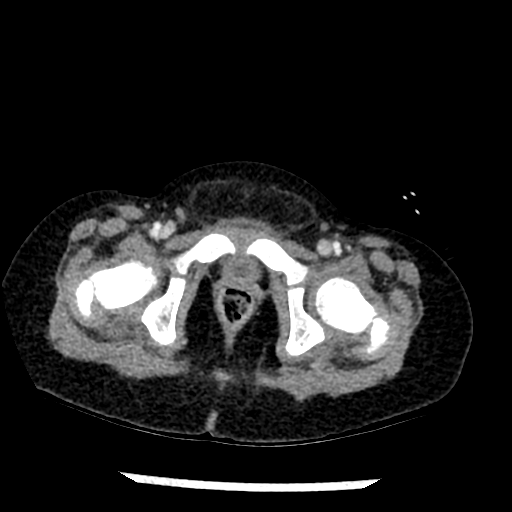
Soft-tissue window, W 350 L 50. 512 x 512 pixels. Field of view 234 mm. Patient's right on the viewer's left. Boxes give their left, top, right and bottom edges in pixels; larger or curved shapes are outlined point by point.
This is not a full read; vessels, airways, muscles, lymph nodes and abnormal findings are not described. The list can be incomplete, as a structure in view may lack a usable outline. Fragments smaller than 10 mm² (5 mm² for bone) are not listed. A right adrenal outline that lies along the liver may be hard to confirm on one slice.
CT, axial slice, 3-year-old female, IV contrast given.
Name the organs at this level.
Right proximal femur, rectum, urinary bladder and left proximal femur.
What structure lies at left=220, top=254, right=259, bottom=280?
Urinary bladder.
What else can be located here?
- Right proximal femur: outline (130, 259) (140, 260) (151, 267) (157, 279) (156, 287) (137, 300) (120, 307) (105, 309) (97, 299) (93, 298) (89, 303) (91, 314) (87, 318) (83, 318) (76, 296) (77, 286) (91, 274) (114, 268)
- Rectum: left=217, top=283, right=255, bottom=330
- Left proximal femur: outline (331, 278) (344, 278) (355, 283) (361, 295) (374, 309) (373, 317) (379, 318) (389, 325) (387, 340) (372, 352) (368, 353) (371, 342) (371, 323) (364, 331) (351, 333) (327, 324) (318, 313) (315, 303) (316, 294) (319, 288)
- Other bones: outline (172, 278) (182, 279) (185, 283) (175, 317) (175, 337) (170, 343) (161, 344) (152, 337) (141, 317) (146, 308) (153, 301) (166, 293); outline (210, 234) (220, 234) (225, 236) (233, 244) (234, 251) (223, 253) (209, 262) (201, 262) (197, 259) (194, 259) (188, 264) (185, 269) (185, 272) (181, 273) (176, 266) (176, 262) (203, 238); outline (258, 239) (267, 239) (274, 242) (295, 262) (305, 268) (306, 271) (303, 278) (296, 283) (288, 284) (287, 276) (283, 271) (272, 269) (256, 255) (248, 253) (248, 247); outline (294, 288) (303, 289) (303, 310) (321, 327) (324, 335) (324, 338) (321, 341) (297, 355) (290, 354) (285, 347) (290, 332) (288, 291)
- Skin surface: outline (228, 161) (260, 162) (286, 170) (311, 184) (348, 215) (407, 234) (448, 262) (469, 302) (472, 335) (461, 373) (445, 396) (410, 413) (315, 442) (252, 446) (202, 435) (147, 432) (77, 410) (36, 383) (20, 353) (1, 301) (1, 276) (31, 231) (55, 208) (78, 195) (95, 190) (146, 194) (192, 169)